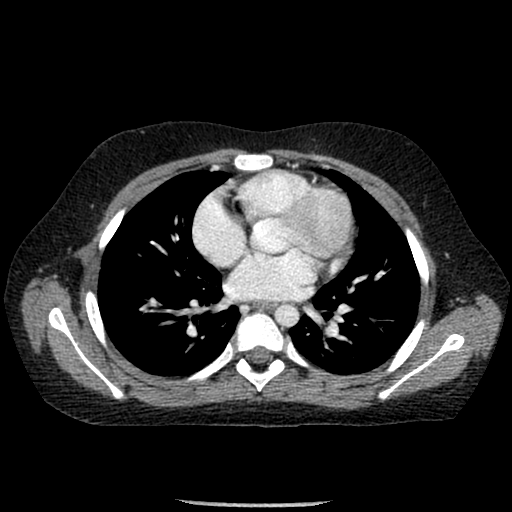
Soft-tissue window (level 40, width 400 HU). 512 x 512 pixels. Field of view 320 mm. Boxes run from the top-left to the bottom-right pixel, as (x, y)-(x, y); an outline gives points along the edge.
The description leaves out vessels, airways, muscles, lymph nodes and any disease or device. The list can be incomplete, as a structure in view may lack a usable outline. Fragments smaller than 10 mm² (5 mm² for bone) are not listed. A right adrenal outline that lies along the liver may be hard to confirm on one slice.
Axial CT, 11-year-old male, contrast-enhanced.
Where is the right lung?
Outline (187, 172) (222, 172) (227, 175) (197, 204) (190, 232) (195, 251) (213, 267) (220, 282) (213, 283) (199, 274) (194, 278) (220, 289) (221, 296) (216, 301) (206, 299) (202, 303) (191, 297) (183, 307) (167, 307) (152, 294) (141, 298) (137, 311) (140, 316) (168, 316) (153, 327) (154, 332) (162, 326) (181, 322) (179, 325) (185, 327) (187, 337) (187, 346) (183, 350) (185, 356) (199, 340) (206, 338) (199, 329) (202, 315) (218, 314) (235, 307) (239, 316) (225, 346) (203, 366) (189, 373) (151, 373) (131, 361) (116, 346) (106, 328) (98, 302) (102, 259) (106, 247) (132, 209) (167, 181) with a hole (176, 213) (179, 218) (182, 215) (187, 219) (180, 241) (173, 244) (169, 239) (169, 226) (173, 224) with a hole (150, 239) (162, 244) (170, 252) (170, 257) (166, 258) (148, 244) (146, 242) with a hole (173, 267) (179, 271) (185, 268) (186, 271) (177, 278) (171, 270).
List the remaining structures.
- Vertebral canal: (250, 348)-(268, 363)
- Left lung: outline (331, 170) (354, 182) (395, 223) (409, 247) (419, 280) (417, 311) (404, 339) (374, 367) (350, 373) (330, 371) (315, 363) (295, 345) (290, 334) (290, 330) (303, 318) (308, 318) (321, 333) (323, 349) (329, 353) (336, 352) (330, 346) (330, 339) (350, 346) (354, 343) (341, 332) (340, 327) (346, 321) (345, 315) (354, 312) (357, 304) (342, 301) (334, 309) (322, 309) (314, 304) (318, 291) (336, 278) (352, 259) (362, 221) (354, 213) (348, 191) (327, 175) with a hole (386, 256) (389, 257) (386, 266) (393, 267) (380, 280) (375, 283) (365, 280) (356, 286) (352, 294) (342, 291) (356, 275) (379, 268) with a hole (368, 314) (397, 319) (381, 322) (384, 326) (382, 333) (366, 318)
- Heart: outline (265, 169) (292, 169) (323, 176) (338, 185) (349, 201) (353, 215) (353, 239) (347, 258) (339, 271) (312, 293) (274, 299) (236, 289) (205, 260) (195, 243) (192, 223) (200, 202) (227, 180)
- Esophagus: (250, 301)-(273, 313)
- Bone: outline (54, 308) (58, 308) (60, 310) (73, 341) (77, 345) (79, 350) (88, 361) (111, 384) (121, 392) (121, 395) (119, 397) (113, 394) (110, 387) (104, 380) (82, 359) (72, 341) (61, 330) (51, 325) (49, 321) (49, 314); outline (90, 293) (93, 295) (97, 303) (102, 323) (103, 341) (101, 341) (96, 335) (90, 323) (88, 313) (86, 310) (86, 296); outline (121, 211) (123, 212) (123, 214) (117, 228) (109, 240) (101, 246) (100, 238) (104, 230) (110, 221); outline (229, 344) (231, 346) (231, 356) (222, 366) (204, 377) (195, 377) (196, 374) (213, 363) (224, 352); (235, 155)-(271, 169); outline (240, 360) (244, 360) (249, 366) (249, 370) (255, 374) (265, 373) (269, 369) (270, 365) (276, 360) (280, 360) (283, 363) (283, 368) (279, 373) (269, 379) (258, 390) (257, 387) (251, 381) (238, 371) (236, 366); (238, 314)-(283, 350); (287, 343)-(305, 365); outline (452, 334) (458, 334) (463, 338) (463, 343) (460, 347) (457, 349) (445, 351) (432, 360) (425, 367) (402, 381) (385, 397) (380, 396) (381, 392) (389, 389) (405, 375) (432, 358) (439, 351) (447, 338); outline (419, 323) (422, 323) (423, 327) (419, 339) (414, 348) (400, 365) (390, 370) (390, 367) (398, 351); outline (409, 231) (416, 239) (425, 257) (428, 269) (428, 276) (426, 280) (422, 276) (416, 265) (410, 244) (408, 242) (407, 233)
- Body surface (skin): outline (169, 120) (196, 120) (250, 130) (276, 130) (316, 122) (356, 122) (398, 132) (428, 155) (445, 179) (468, 225) (510, 282) (510, 297) (489, 359) (472, 391) (452, 416) (437, 421) (375, 426) (110, 426) (74, 419) (44, 398) (22, 359) (4, 304) (4, 286) (14, 254) (98, 144) (122, 130)